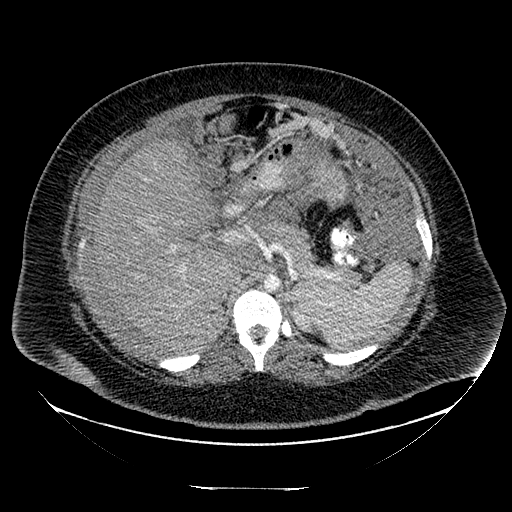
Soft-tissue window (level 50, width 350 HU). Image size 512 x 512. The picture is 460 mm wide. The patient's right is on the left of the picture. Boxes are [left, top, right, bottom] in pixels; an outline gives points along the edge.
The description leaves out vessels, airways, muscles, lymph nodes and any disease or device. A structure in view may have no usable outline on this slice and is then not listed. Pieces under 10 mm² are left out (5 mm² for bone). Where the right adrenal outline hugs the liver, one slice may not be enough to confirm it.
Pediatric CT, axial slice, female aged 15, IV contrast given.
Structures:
[{"structure": "spinal canal", "location": ["[248, 324, 267, 339]"]},
{"structure": "liver", "location": ["outline 165,136 173,136 187,147 206,181 219,220 212,237 226,245 255,246 262,256 261,266 220,298 219,308 226,319 222,333 203,349 185,354 169,351 127,321 111,305 100,288 93,245 95,215 112,175 141,146", "outline 231,113 236,115 236,121 234,127 228,134 207,135 205,138 207,141 213,142 224,151 222,164 226,171 226,176 221,183 213,186 209,181 203,166 200,148 196,137 197,130 201,122 205,120 220,120"], "area": "198.7 cm²"},
{"structure": "spleen", "location": ["outline 394,260 403,260 411,266 414,276 412,287 389,323 375,336 361,343 346,347 329,344 292,300 291,291 300,282 317,279 354,290"], "area": "50.7 cm²"},
{"structure": "stomach", "location": ["outline 293,137 317,142 337,161 348,183 343,201 331,204 297,189 282,192 262,190 254,195 246,195 236,188 238,182 273,147"], "area": "38.0 cm²"},
{"structure": "pancreas", "location": ["outline 273,218 279,218 303,227 312,240 316,261 323,266 328,264 340,266 361,274 362,277 358,285 351,289 319,277 298,279 289,252 281,243 273,242 264,230 264,224"], "area": "20.6 cm²"},
{"structure": "duodenum", "location": ["outline 234,189 243,196 256,196 256,198 249,208 241,216 233,220 227,220 220,215 219,209 225,198"], "area": "5.8 cm²"},
{"structure": "large intestine", "location": ["[246, 103, 268, 125]", "[329, 216, 361, 267]"], "area": "13.4 cm²"},
{"structure": "left kidney", "location": ["outline 293,311 298,312 305,318 312,327 314,332 313,333 302,330 295,324 292,316"], "area": "2.1 cm²"},
{"structure": "bones", "location": ["outline 195,354 199,357 198,360 193,365 183,370 173,371 160,365 161,362 167,359 191,356", "outline 254,290 267,294 277,303 282,316 280,325 287,321 291,332 287,335 281,327 278,329 278,337 266,351 261,370 256,368 252,354 240,342 233,315 236,301 244,293 with a hole 257,323 266,326 269,330 265,336 265,342 259,346 252,342 247,333 249,328", "outline 368,346 375,346 376,348 367,357 347,365 332,363 325,359 324,357 325,354 343,354 363,349", "outline 417,220 424,220 430,232 431,253 429,257 417,227"]},
{"structure": "skin surface", "location": ["outline 215,62 283,62 341,72 388,93 426,127 464,188 478,239 505,302 494,349 476,378 448,383 399,403 328,425 279,430 207,429 161,421 115,405 23,355 13,336 11,319 23,263 25,224 35,188 55,148 87,109 115,90 159,72"]}]